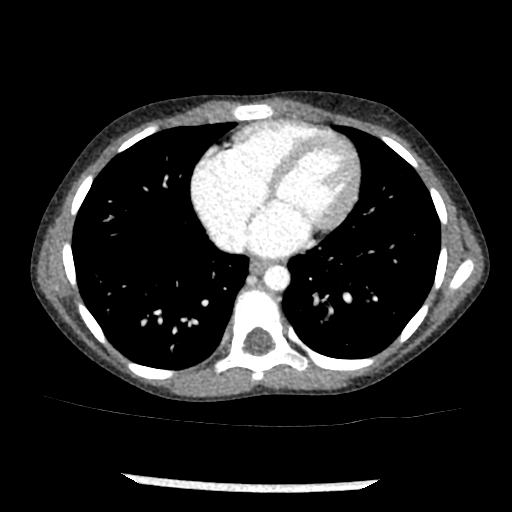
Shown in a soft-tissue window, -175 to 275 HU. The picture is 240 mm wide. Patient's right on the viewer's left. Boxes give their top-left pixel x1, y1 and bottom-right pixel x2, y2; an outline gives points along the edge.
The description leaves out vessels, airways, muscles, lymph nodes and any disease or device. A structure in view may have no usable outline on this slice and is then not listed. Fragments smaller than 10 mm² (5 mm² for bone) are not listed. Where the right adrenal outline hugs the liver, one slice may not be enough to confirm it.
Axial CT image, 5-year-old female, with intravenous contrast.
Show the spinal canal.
Outline [254, 329, 262, 329, 269, 334, 272, 341, 272, 345, 266, 353, 256, 355, 250, 353, 246, 349, 246, 336, 250, 331].
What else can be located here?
- Right lung: outline [228, 122, 233, 126, 218, 137, 193, 166, 189, 177, 189, 201, 208, 240, 221, 252, 245, 257, 247, 274, 235, 294, 219, 342, 206, 357, 177, 369, 138, 363, 110, 341, 80, 292, 72, 252, 78, 211, 108, 163, 137, 142, 180, 126] with a hole [158, 307, 164, 313, 164, 322, 159, 326, 152, 317, 142, 328, 139, 320] with a hole [177, 315, 195, 317, 200, 324, 188, 328, 176, 321]
- Left lung: outline [342, 127, 354, 128, 377, 138, 416, 172, 429, 193, 440, 231, 433, 282, 419, 308, 386, 347, 373, 355, 353, 359, 324, 355, 308, 346, 298, 336, 282, 308, 282, 298, 291, 280, 289, 261, 317, 246, 347, 217, 359, 198, 360, 157, 354, 143, 340, 130]
- Heart: outline [270, 118, 295, 119, 329, 128, 351, 142, 359, 161, 357, 194, 347, 213, 316, 242, 282, 257, 252, 255, 219, 244, 200, 220, 191, 196, 194, 172, 209, 149, 241, 127]
- Esophagus: x1=250 y1=260 x2=270 y2=274
- Left nipple region: x1=372 y1=113 x2=390 y2=122
- Bones: x1=62 y1=244 x2=75 y2=284; x1=71 y1=176 x2=91 y2=214; x1=79 y1=305 x2=104 y2=342; outline [149, 127, 154, 127, 154, 131, 139, 139, 128, 147, 120, 151, 118, 150, 125, 141]; x1=128 y1=364 x2=172 y2=379; outline [252, 290, 264, 292, 275, 303, 282, 326, 282, 335, 289, 347, 307, 360, 304, 369, 298, 370, 289, 364, 280, 363, 264, 370, 260, 379, 253, 379, 254, 372, 241, 366, 217, 371, 216, 365, 230, 353, 238, 298, 243, 293] with a hole [256, 326, 267, 330, 275, 342, 275, 347, 261, 356, 244, 353, 241, 349, 246, 334]; outline [257, 104, 264, 104, 268, 106, 271, 109, 272, 113, 264, 118, 243, 120, 238, 119, 234, 115, 234, 110, 238, 106]; outline [290, 328, 292, 329, 298, 340, 304, 346, 322, 356, 342, 360, 370, 359, 372, 360, 372, 362, 366, 366, 354, 370, 331, 370, 323, 368, 313, 361, 308, 352, 299, 343, 289, 337, 288, 330]; outline [383, 136, 391, 138, 407, 150, 416, 161, 417, 165, 414, 166, 411, 164, 389, 146, 382, 138]; x1=400 y1=305 x2=427 y2=341; x1=431 y1=188 x2=447 y2=223; x1=435 y1=248 x2=447 y2=288; x1=450 y1=260 x2=473 y2=288
- Skin surface: outline [294, 90, 333, 92, 377, 102, 399, 114, 428, 142, 459, 184, 485, 240, 487, 276, 472, 303, 440, 337, 408, 362, 370, 385, 338, 394, 181, 401, 143, 390, 88, 357, 50, 317, 36, 294, 31, 276, 32, 250, 42, 217, 82, 151, 116, 119, 148, 104, 197, 95, 247, 95]